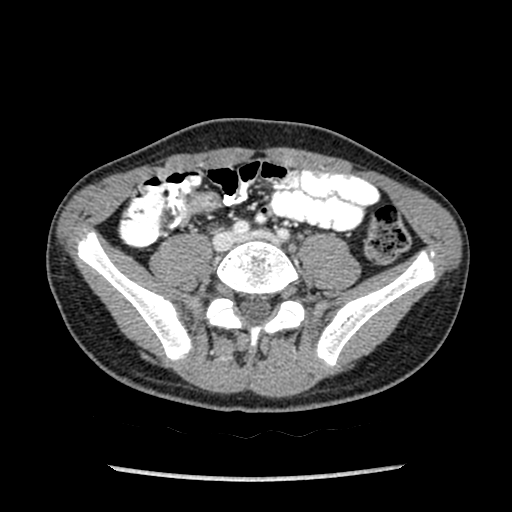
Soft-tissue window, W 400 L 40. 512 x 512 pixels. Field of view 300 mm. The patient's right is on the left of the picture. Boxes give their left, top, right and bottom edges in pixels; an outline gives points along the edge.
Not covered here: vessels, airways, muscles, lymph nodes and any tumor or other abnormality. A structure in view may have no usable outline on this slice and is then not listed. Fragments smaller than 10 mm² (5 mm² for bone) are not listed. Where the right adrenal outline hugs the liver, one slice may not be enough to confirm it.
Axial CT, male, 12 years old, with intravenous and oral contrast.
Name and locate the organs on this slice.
[{"structure": "large intestine", "location": ["outline (193, 169) (203, 173) (203, 180) (185, 201) (191, 210) (187, 221) (178, 229) (142, 247) (133, 248) (124, 245) (118, 236) (118, 220) (136, 187) (158, 174)", "outline (386, 202) (391, 202) (396, 207) (411, 237) (412, 245) (409, 250) (401, 253) (390, 263) (381, 266) (370, 262) (366, 258) (364, 254) (364, 238) (372, 210)"]},
{"structure": "small intestine", "location": ["outline (258, 159) (293, 169) (355, 176) (377, 187) (381, 196) (366, 208) (356, 228) (345, 231) (278, 216) (272, 216) (262, 224) (257, 223) (254, 220) (257, 209) (268, 203) (273, 194) (271, 184) (261, 177) (249, 188) (244, 202) (193, 214) (187, 200) (195, 191) (223, 194) (215, 183) (206, 178) (206, 168) (238, 168)"]},
{"structure": "skeleton", "location": ["outline (91, 232) (95, 234) (109, 260) (122, 274) (139, 286) (161, 296) (172, 305) (176, 317) (190, 341) (190, 348) (182, 357) (177, 359) (168, 357) (158, 336) (132, 303) (78, 255) (79, 243)", "outline (219, 298) (226, 298) (232, 302) (231, 308) (234, 315) (238, 318) (241, 323) (240, 327) (226, 327) (210, 323) (210, 320) (206, 315) (208, 308) (214, 300)", "outline (254, 241) (270, 244) (280, 250) (292, 265) (297, 277) (281, 289) (262, 293) (239, 291) (223, 282) (217, 274) (217, 269) (223, 259) (239, 245)", "left=251, top=327, right=260, bottom=345", "outline (285, 301) (294, 301) (300, 304) (304, 311) (303, 319) (300, 321) (298, 325) (293, 327) (283, 327) (273, 332) (266, 331) (264, 328) (265, 325) (277, 315) (280, 310) (280, 306)", "outline (422, 252) (427, 255) (433, 265) (433, 278) (406, 291) (373, 314) (343, 345) (333, 365) (319, 357) (317, 354) (318, 343) (339, 310) (347, 303) (391, 283)"]},
{"structure": "outer skin contour", "location": ["outline (219, 118) (293, 121) (332, 130) (423, 180) (456, 210) (469, 242) (469, 267) (463, 299) (441, 346) (409, 377) (368, 397) (317, 409) (283, 413) (218, 411) (133, 389) (104, 372) (76, 343) (60, 315) (46, 271) (48, 232) (59, 204) (69, 190) (92, 170) (182, 128)"]}]